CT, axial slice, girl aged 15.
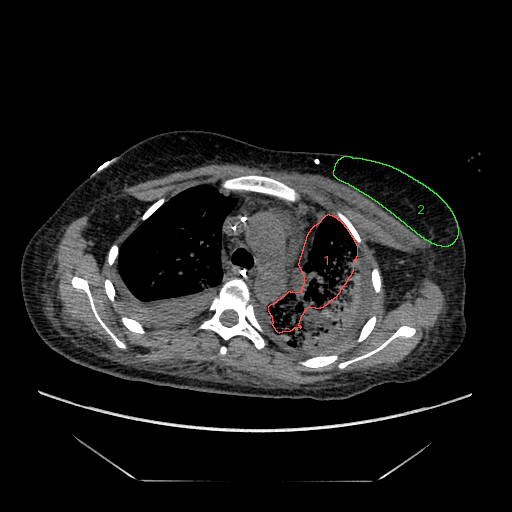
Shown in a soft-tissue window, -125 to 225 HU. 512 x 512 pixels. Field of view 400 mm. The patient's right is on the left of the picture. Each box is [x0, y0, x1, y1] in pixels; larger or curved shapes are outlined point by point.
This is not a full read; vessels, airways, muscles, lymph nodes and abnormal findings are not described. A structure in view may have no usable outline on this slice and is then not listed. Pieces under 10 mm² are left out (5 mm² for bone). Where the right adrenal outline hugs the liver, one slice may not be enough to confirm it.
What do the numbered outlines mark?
1: left lung
2: left breast
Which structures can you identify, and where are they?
- Spinal canal: [219, 309, 237, 326]
- Right lung: outline 200,185 211,186 223,196 235,200 221,225 219,253 223,274 220,282 216,285 203,282 199,291 185,295 149,301 139,299 120,274 118,256 122,244 163,204 177,194
- Left lung: outline 327,214 344,224 357,245 353,271 336,297 323,307 308,307 304,311 298,324 300,328 279,333 272,325 268,306 288,291 299,292 302,289 304,277 298,263 306,236
- Esophagus: [229, 267, 253, 281]
- Right breast: outline 172,131 204,131 243,142 250,146 249,159 242,165 226,162 168,173 135,185 123,185 118,182 114,165 122,153 148,138
- Left breast: outline 343,156 392,166 436,193 450,208 457,222 458,235 455,241 448,246 431,243 376,201 337,179 333,175 334,166
- Bones: outline 75,277 81,278 86,281 89,289 89,294 91,296 92,303 96,309 96,314 98,318 111,333 123,344 122,347 118,346 115,340 96,321 94,317 94,311 89,304 89,295 81,288 74,287 72,284 72,279; [105, 281, 114, 299]; [108, 246, 117, 263]; [123, 318, 142, 333]; [144, 200, 162, 217]; outline 232,280 240,280 247,288 248,297 244,301 247,306 250,306 253,309 254,317 259,326 255,330 263,341 263,345 261,347 257,347 252,340 244,335 237,334 225,339 216,331 203,327 203,324 210,320 215,314 212,304 220,296 223,288 with a hole 231,285 237,286 242,291 244,296 243,300 226,292 225,289 with a hole 228,308 234,309 239,317 239,321 229,328 223,326 218,319 219,315; [221, 348, 225, 353]; outline 246,176 260,176 274,180 291,189 293,191 293,198 289,199 280,195 255,191 251,189 227,187 225,184 229,180 242,178; [305, 356, 335, 367]; outline 340,216 344,217 354,228 359,236 358,240 355,238; outline 402,326 410,327 415,332 409,337 397,336 388,342 377,353 373,353 364,359 357,360 344,367 340,366 344,362 348,362 358,356 378,348 385,341 387,341 393,336; outline 371,318 375,319 375,324 367,336 361,340 360,335 362,329; [372, 270, 380, 291]
- Skin surface: outline 183,130 221,134 270,150 366,158 398,168 435,191 455,216 465,250 465,333 450,358 414,381 386,383 351,397 323,401 221,395 129,381 80,365 54,351 34,328 24,302 21,268 28,243 70,194 101,165 143,140